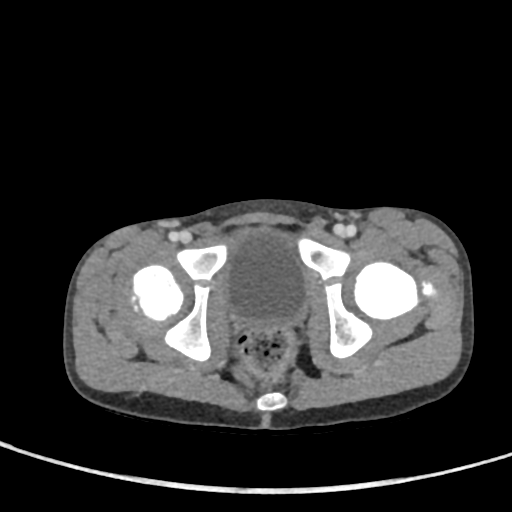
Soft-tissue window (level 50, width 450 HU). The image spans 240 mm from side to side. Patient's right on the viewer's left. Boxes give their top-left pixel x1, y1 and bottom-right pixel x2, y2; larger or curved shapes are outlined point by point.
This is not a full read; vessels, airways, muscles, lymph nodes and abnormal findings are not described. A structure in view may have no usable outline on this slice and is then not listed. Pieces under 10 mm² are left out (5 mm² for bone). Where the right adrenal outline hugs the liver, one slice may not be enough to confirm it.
CT, axial slice, 5-year-old male, contrast given.
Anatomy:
The urinary bladder is at outline [264, 232, 280, 234, 293, 243, 307, 276, 307, 307, 303, 315, 291, 323, 248, 323, 235, 318, 228, 308, 225, 275, 234, 238]. The rectum is at outline [247, 325, 285, 326, 293, 332, 295, 350, 283, 377, 279, 381, 267, 382, 254, 377, 236, 359, 232, 350, 232, 339, 239, 330]. Right femoral head: x1=130 y1=265 x2=183 y2=320. The left proximal femur is at outline [373, 262, 388, 262, 417, 281, 427, 278, 437, 290, 438, 296, 435, 298, 422, 295, 412, 309, 395, 317, 379, 319, 366, 314, 355, 302, 354, 285, 362, 268]. The other bones are at outline [197, 285, 208, 290, 205, 309, 205, 329, 209, 343, 209, 355, 204, 360, 197, 360, 189, 357, 170, 346, 165, 339, 167, 332, 192, 311, 195, 304, 194, 289]; x1=178 y1=246 x2=225 y2=280; x1=258 y1=393 x2=282 y2=409; x1=299 y1=239 x2=349 y2=278; outline [333, 284, 338, 284, 341, 288, 340, 295, 344, 307, 367, 324, 371, 330, 369, 339, 360, 348, 346, 357, 337, 357, 330, 349, 330, 318, 326, 288]. Skin surface: outline [252, 199, 297, 200, 336, 208, 403, 207, 425, 212, 444, 223, 465, 251, 472, 281, 473, 347, 467, 369, 457, 385, 439, 399, 400, 415, 288, 430, 167, 425, 112, 413, 84, 399, 66, 372, 63, 321, 70, 280, 85, 252, 102, 237, 124, 226].